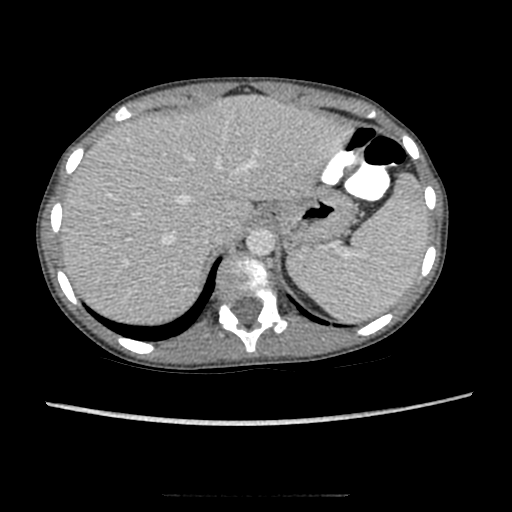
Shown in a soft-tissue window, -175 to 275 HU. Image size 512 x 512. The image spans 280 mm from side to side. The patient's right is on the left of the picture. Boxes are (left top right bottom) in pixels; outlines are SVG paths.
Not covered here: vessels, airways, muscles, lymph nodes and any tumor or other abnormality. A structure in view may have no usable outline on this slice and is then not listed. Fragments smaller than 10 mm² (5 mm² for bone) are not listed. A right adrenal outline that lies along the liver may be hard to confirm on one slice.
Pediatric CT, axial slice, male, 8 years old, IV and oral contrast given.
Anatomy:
| Organ or tissue | Where |
|---|---|
| Spinal canal | (230 297 264 323) |
| Right lung | outline M211 272H214L213 289L211 294L199 314L189 326L175 335H171L164 339H136L111 329L102 321L105 319L116 324H124L126 326H143L147 328H154L169 324L183 316L195 304L200 297Z |
| Liver | outline M238 95H258L321 110L341 117L355 127L349 139L327 160L317 182L303 195L289 199H259L253 203V217L249 225L211 264L196 298L184 311L159 324L128 323L100 313L83 299L65 267L63 204L73 174L99 140L131 118L148 112L199 106Z |
| Spleen | outline M400 173L416 177L425 205L427 242L417 271L399 299L381 314L358 323L333 317L291 278L286 269L287 257L294 250L313 246H348L357 229L392 195Z |
| Stomach | outline M323 185L353 200L357 208L354 222L335 239L287 251L278 229L268 217L269 206L278 201L302 198Z |
| Large intestine | outline M359 127H370L389 136L402 146L407 154V160L404 163L388 166L385 169L389 178L387 189L374 200L362 199L349 192L345 187L348 178L345 171L335 183H329L322 177L331 159Z |
| Skeleton | (50 203 62 231); (57 272 76 303); (66 148 83 173); (115 107 131 120); outline M121 338H126L149 344L152 347V349L147 353L140 354L134 352L124 347L119 342Z; outline M260 289L270 292L275 297L276 309L279 319L284 321L286 326L278 333L274 329L278 323L274 321L258 336L255 342L254 350L248 351L240 337L232 331L226 329L220 322L219 312L222 306L228 308L237 319L238 322L236 324V328L239 330L242 329L249 333L255 329L260 328L262 325L258 321V316L263 307V300L257 295V291Z; (246 261 266 285); (358 314 391 335); (403 136 418 158); (422 247 435 275); (424 187 435 208) |
| Outer skin contour | outline M232 76L291 78L345 88L371 99L408 128L425 149L445 191L448 225L443 264L431 291L407 321L383 339L356 351L304 363L190 372L140 367L96 344L56 303L44 278L36 244L40 204L62 154L115 103L135 92L167 82Z |